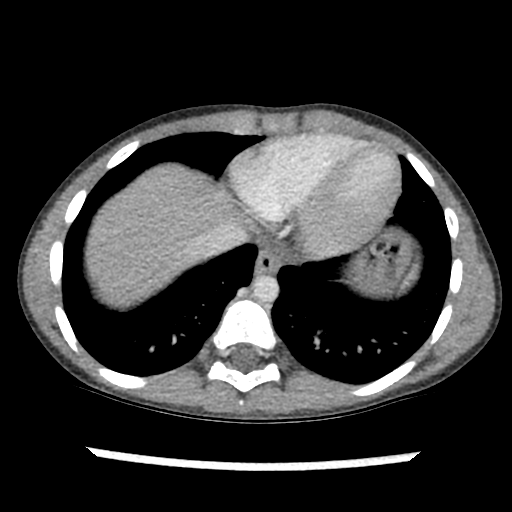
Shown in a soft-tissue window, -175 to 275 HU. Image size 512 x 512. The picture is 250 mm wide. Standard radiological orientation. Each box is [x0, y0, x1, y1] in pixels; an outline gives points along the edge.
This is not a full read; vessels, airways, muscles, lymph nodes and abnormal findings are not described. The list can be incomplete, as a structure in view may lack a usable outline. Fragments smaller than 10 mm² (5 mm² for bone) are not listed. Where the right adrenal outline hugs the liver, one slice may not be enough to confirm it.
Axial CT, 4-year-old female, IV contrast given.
On this slice:
| Structure | Location |
|---|---|
| Spinal canal | [226, 342, 261, 371] |
| Right lung | outline 200,132 256,136 258,140 238,151 218,175 174,159 158,161 110,194 95,209 85,230 79,257 81,277 90,298 114,313 136,310 194,268 247,244 257,251 251,279 236,289 224,306 215,328 185,362 146,375 117,371 100,362 85,348 64,308 62,271 66,237 88,195 109,171 147,144 |
| Left lung | outline 402,158 429,187 443,212 451,256 447,291 430,333 406,359 375,379 342,381 304,365 277,333 272,321 272,308 281,291 278,273 284,266 300,268 311,265 331,273 334,276 331,282 363,300 390,303 408,296 420,281 425,254 420,240 393,221 402,194 with a hole 318,331 321,343 316,350 312,341 |
| Heart | outline 300,131 343,133 377,140 391,147 398,157 401,186 392,211 369,240 348,253 314,260 292,256 222,182 221,177 230,161 244,150 272,136 |
| Esophagus | [254, 251, 282, 275] |
| Liver | outline 163,163 181,164 215,179 253,228 251,237 245,243 186,267 133,305 110,305 94,291 86,274 84,255 90,227 99,209 110,198 147,170 |
| Spleen | [398, 256, 421, 296] |
| Stomach | outline 392,226 401,228 412,236 413,255 411,261 393,295 390,297 363,295 347,283 346,269 361,248 |
| Bones | [49, 241, 62, 283]; outline 57,306 65,314 73,332 75,338 75,345 77,348 76,351 69,345 64,338 57,322 55,316 55,308; [65, 190, 85, 222]; outline 101,368 140,378 145,383 141,387 137,388 124,388 118,386 100,375 99,370; [107, 141, 138, 167]; outline 216,362 220,362 227,368 237,370 244,375 254,370 262,370 269,364 273,363 277,367 279,377 277,380 264,381 255,385 247,391 242,391 227,381 211,379 208,376 211,367; [213, 300, 275, 349]; outline 411,361 414,362 411,369 397,381 382,390 368,395 356,395 353,393 354,391 375,382 400,366; [407, 153, 434, 186]; [431, 305, 452, 343]; [445, 208, 458, 238]; [450, 259, 462, 292] |
| Skin surface | outline 215,104 337,104 375,114 415,138 442,165 464,194 497,266 501,309 495,329 484,346 448,378 404,399 351,415 288,423 210,421 138,407 98,392 60,365 33,331 18,293 20,255 36,217 64,179 111,139 157,116 |